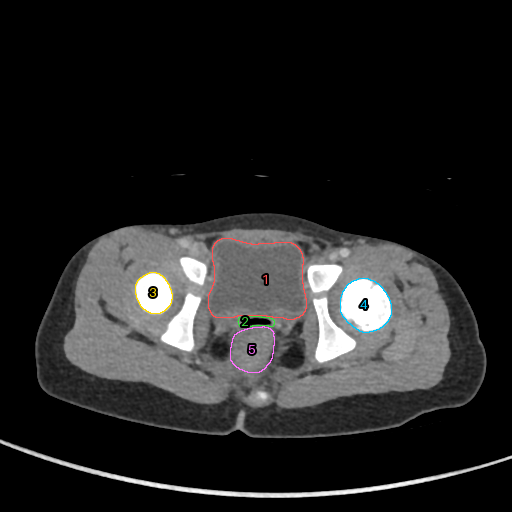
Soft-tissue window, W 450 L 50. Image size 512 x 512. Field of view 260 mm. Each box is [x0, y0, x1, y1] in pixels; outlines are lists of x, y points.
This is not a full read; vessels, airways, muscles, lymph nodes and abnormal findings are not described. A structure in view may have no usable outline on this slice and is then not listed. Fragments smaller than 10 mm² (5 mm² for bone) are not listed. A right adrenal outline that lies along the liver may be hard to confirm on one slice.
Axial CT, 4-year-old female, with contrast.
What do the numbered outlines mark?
1: bladder
2: uterus with cervix
3: head of the right femur
4: head of the left femur
5: rectum
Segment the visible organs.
Head of the right femur: outline 149,272 156,272 162,275 171,289 171,303 164,311 160,313 150,313 146,311 140,306 136,298 135,284 140,277
Bladder: outline 221,238 252,244 295,244 303,257 302,282 306,298 303,314 294,319 265,315 213,316 208,308 208,294 214,281 212,247
Rectum: outline 262,326 270,328 274,333 273,353 270,362 259,372 247,372 239,369 230,360 230,347 234,334 247,328
Uterus with cervix: [237, 316, 274, 327]
Head of the left femur: outline 358,278 368,278 375,281 389,297 391,315 388,321 379,329 369,332 359,331 348,323 340,312 340,297 342,291 348,283
Remaining bones: outline 189,293 199,297 200,300 195,311 192,323 191,331 193,346 190,350 184,350 163,341 161,337 168,329 168,324 182,309 185,302 185,298; outline 184,257 192,258 205,265 206,271 203,283 199,284 192,281 186,275 180,263 180,259; [258, 392, 266, 398]; outline 325,264 339,266 341,268 341,271 336,280 328,289 314,292 308,281 308,268 311,265; outline 324,297 327,300 327,312 330,319 337,327 354,340 355,345 352,349 345,353 320,362 315,356 319,339 319,322 313,301 314,299 320,299
Body surface (skin): outline 247,213 285,214 344,232 388,240 411,248 443,267 465,295 483,345 485,371 476,393 462,405 429,413 391,429 338,437 284,440 239,434 201,435 151,427 66,403 44,390 38,380 35,362 38,328 64,268 83,246 126,226 187,224